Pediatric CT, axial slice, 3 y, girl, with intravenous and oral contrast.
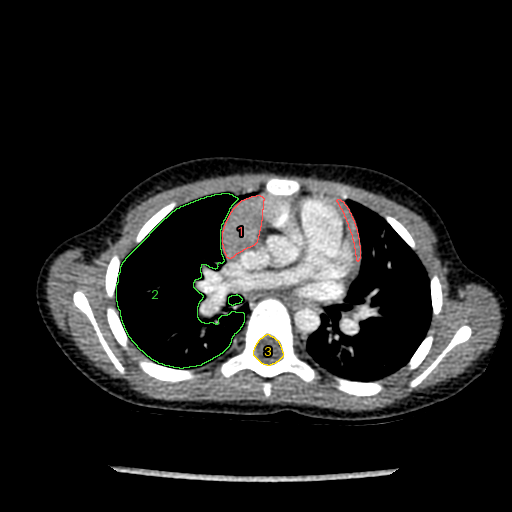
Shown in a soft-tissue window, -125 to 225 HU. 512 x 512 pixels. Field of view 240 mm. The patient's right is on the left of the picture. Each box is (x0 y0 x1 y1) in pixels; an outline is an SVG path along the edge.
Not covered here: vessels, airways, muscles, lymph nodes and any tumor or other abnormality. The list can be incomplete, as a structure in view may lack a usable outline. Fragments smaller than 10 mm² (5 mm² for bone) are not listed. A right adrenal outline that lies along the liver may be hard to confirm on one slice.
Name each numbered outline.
1: thymus
2: right lung
3: spinal canal
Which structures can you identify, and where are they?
Right lung: outline M221 193L232 194L238 199L221 225L220 248L224 261L219 262L215 269L202 264L201 277L193 283L203 295L197 316L202 322L216 324L221 315L231 311L243 312L244 322L229 346L201 365L179 368L158 363L137 347L122 323L116 301L120 266L176 208Z; (228 294 242 305); 30.9 cm²
Thymus: outline M256 195H260L264 198L262 220L257 242L233 257L228 258L226 257L222 244V231L225 222L232 209L241 200Z; outline M337 199H340L344 202L354 220L360 245V258L358 261L356 260L352 235L344 214L336 201Z; 5.1 cm²
Spinal canal: outline M266 334H269L278 340L283 352V356L278 361L270 365L261 363L253 355V350L256 343L260 338Z
Esophagus: (278 294 304 314)
Left lung: outline M350 202L382 218L415 254L429 280L431 317L425 335L405 364L391 373L371 379L339 375L315 360L307 348L309 337L322 324V315L328 308L346 302L350 287L360 272L362 243Z with a hole M375 287L380 290L372 302L380 307L381 316L362 322L360 332L353 338L329 344L325 327L329 324L335 327L340 311L361 302Z; 24.7 cm²
Bones: outline M78 291H80L88 301L97 327L111 352L123 368L122 371H120L115 366L103 348L90 319L74 303L73 296Z; (105 258 119 295); (107 310 126 345); outline M171 204L173 205L172 208L140 240H138L137 236L145 223L161 209Z; outline M144 362L153 363L159 366L179 370L185 372L189 377L173 382L160 380L150 375L144 370L142 365Z; outline M264 300H278L285 308L291 329L293 354L313 371L314 376L309 381L291 371H283L273 376L261 375L249 368L238 370L228 376L222 372L224 364L244 352L246 334L253 311Z with a hole M265 333L274 335L280 341L284 352L283 358L273 365H264L253 355L256 342Z; (264 382 270 397); (267 179 298 194); outline M344 381L374 383L379 387V389L374 394L371 395L357 396L341 389L342 382Z; (387 218 414 245); outline M463 326H467L470 329V336L465 341L456 344L449 350L441 358L436 366L419 383L413 386L411 383L437 359L449 345L456 332Z; (411 337 432 367); (431 278 442 313)
Skin surface: outline M222 156L360 166L391 176L424 198L442 220L461 258L496 289L503 301L504 311L497 338L477 377L438 403L403 415L367 421H334L292 413L228 415L156 409L118 399L89 380L57 345L40 314L36 290L43 264L59 245L95 224L146 178L181 162Z